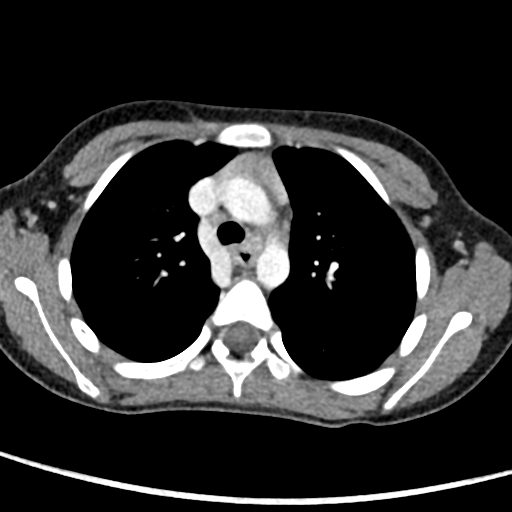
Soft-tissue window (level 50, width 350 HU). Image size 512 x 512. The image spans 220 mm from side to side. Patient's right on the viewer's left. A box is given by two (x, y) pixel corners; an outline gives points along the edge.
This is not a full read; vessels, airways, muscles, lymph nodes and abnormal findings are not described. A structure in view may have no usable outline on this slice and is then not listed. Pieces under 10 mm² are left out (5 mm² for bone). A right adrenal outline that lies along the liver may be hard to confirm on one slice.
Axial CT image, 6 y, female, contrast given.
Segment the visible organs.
The spinal canal is at (225, 322)-(256, 353). Right lung: outline (166, 142) (183, 142) (194, 148) (217, 144) (232, 150) (232, 155) (225, 162) (195, 179) (185, 191) (187, 205) (197, 219) (195, 237) (209, 263) (208, 277) (217, 289) (217, 300) (203, 320) (197, 336) (186, 347) (164, 359) (140, 361) (105, 343) (88, 324) (72, 284) (72, 252) (84, 220) (112, 179) (133, 158) with a hole (181, 229) (187, 235) (178, 244) (146, 241) (153, 235) (168, 237) with a hole (160, 267) (167, 269) (170, 275) (162, 278) (151, 290) (151, 283). Left lung at outline (281, 148) (322, 150) (345, 161) (395, 217) (413, 252) (415, 299) (409, 324) (397, 344) (380, 362) (360, 375) (330, 379) (307, 371) (288, 352) (282, 328) (272, 314) (270, 297) (286, 282) (292, 269) (290, 241) (294, 208) (274, 158) (275, 152) with a hole (332, 259) (340, 263) (340, 268) (331, 292) (322, 281) (321, 270). The thymus is at outline (252, 152) (264, 154) (273, 164) (287, 195) (287, 201) (285, 204) (280, 204) (269, 187) (260, 178) (249, 171) (242, 171) (224, 179) (219, 179) (217, 177) (219, 171) (234, 159) (243, 154). The esophagus is at (230, 246)-(257, 267). The skeleton is at outline (18, 277) (27, 278) (35, 285) (38, 295) (38, 301) (49, 328) (73, 365) (97, 389) (98, 393) (95, 396) (82, 390) (79, 386) (73, 369) (50, 338) (40, 317) (36, 305) (26, 294) (16, 287) (15, 280); (58, 259)-(71, 299); (71, 318)-(98, 351); outline (128, 153) (130, 153) (129, 157) (116, 171) (92, 203) (86, 208) (86, 200) (103, 173) (114, 161); outline (205, 326) (209, 330) (209, 337) (207, 341) (195, 356) (186, 364) (185, 367) (179, 371) (158, 378) (136, 378) (122, 375) (115, 368) (117, 364) (121, 363) (157, 363) (168, 360) (188, 348) (199, 337); outline (276, 332) (280, 333) (283, 347) (298, 370) (295, 370) (290, 366) (287, 375) (278, 378) (272, 373) (268, 365) (268, 359) (264, 358) (243, 378) (240, 385) (240, 393) (236, 396) (234, 394) (234, 382) (232, 377) (212, 351) (214, 342) (218, 339) (227, 348) (228, 353) (225, 357) (227, 360) (237, 363) (253, 363) (255, 360) (251, 353) (260, 340) (264, 339) (269, 352) (286, 364) (287, 362) (277, 352) (271, 341) (272, 336); (213, 280)-(271, 330); (220, 125)-(269, 145); outline (387, 368) (393, 369) (393, 373) (389, 379) (379, 387) (366, 393) (350, 395) (342, 393) (332, 387) (336, 383) (360, 378); outline (339, 150) (344, 150) (354, 155) (370, 169) (387, 195) (387, 201) (380, 195) (368, 180) (340, 153); outline (462, 311) (467, 312) (471, 315) (471, 321) (469, 324) (464, 328) (454, 332) (444, 342) (426, 371) (400, 396) (391, 407) (386, 408) (385, 405) (389, 399) (425, 363) (444, 335) (451, 319) (458, 312); outline (421, 315) (424, 315) (426, 320) (420, 338) (409, 353) (402, 355) (400, 353) (402, 340) (412, 322) (418, 316); (416, 249)-(429, 297). Outer skin contour at outline (158, 99) (344, 112) (379, 120) (416, 139) (436, 157) (476, 208) (510, 229) (510, 353) (474, 388) (450, 405) (417, 419) (383, 426) (323, 428) (274, 417) (213, 411) (119, 414) (67, 400) (28, 377) (1, 356) (0, 351) (1, 185) (32, 169) (70, 130) (89, 116) (118, 104).